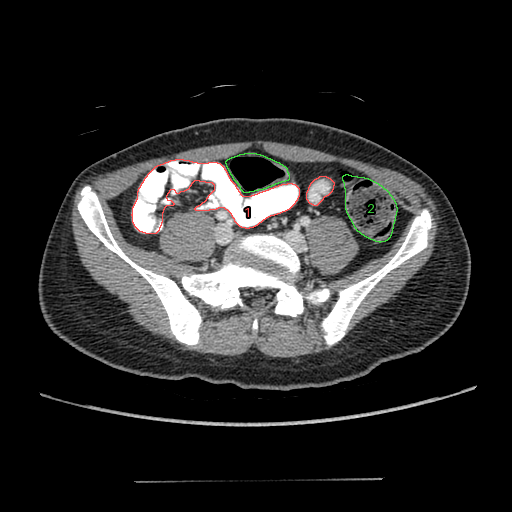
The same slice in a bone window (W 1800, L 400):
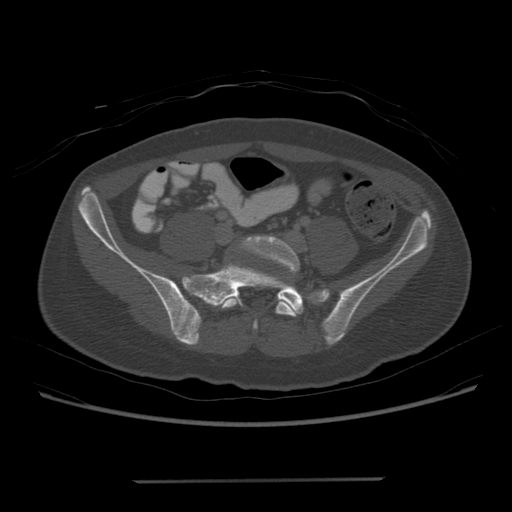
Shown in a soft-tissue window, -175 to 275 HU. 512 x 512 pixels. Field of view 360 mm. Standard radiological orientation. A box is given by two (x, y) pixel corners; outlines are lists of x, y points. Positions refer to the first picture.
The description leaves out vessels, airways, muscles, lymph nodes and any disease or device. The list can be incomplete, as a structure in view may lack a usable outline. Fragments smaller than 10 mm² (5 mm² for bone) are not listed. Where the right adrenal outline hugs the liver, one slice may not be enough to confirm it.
Axial CT, 15-year-old male, with intravenous and oral contrast.
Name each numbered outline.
1: small intestine
2: large intestine
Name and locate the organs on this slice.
Small intestine: outline (175, 159) (220, 163) (243, 196) (287, 183) (299, 188) (299, 196) (289, 209) (245, 228) (239, 226) (223, 207) (195, 210) (214, 189) (211, 182) (195, 180) (184, 191) (169, 191) (166, 197) (174, 204) (164, 208) (162, 222) (156, 233) (139, 231) (131, 215) (138, 188) (155, 166); outline (319, 176) (326, 176) (330, 178) (334, 182) (334, 185) (332, 191) (328, 195) (325, 196) (317, 205) (313, 205) (309, 203) (306, 199) (306, 192) (310, 183)
Large intestine: outline (244, 153) (260, 154) (279, 162) (287, 168) (289, 179) (263, 189) (243, 192) (230, 174) (225, 161) (231, 157); outline (345, 174) (368, 178) (378, 183) (394, 199) (397, 211) (391, 235) (387, 240) (375, 241) (361, 234) (354, 227) (345, 209) (345, 189) (342, 180) (342, 176)
Skeleton: outline (86, 186) (97, 196) (110, 233) (124, 254) (140, 267) (173, 281) (183, 296) (198, 311) (201, 321) (197, 330) (199, 334) (197, 343) (189, 345) (176, 338) (171, 331) (167, 312) (151, 284) (135, 268) (109, 249) (88, 227) (77, 208) (83, 197) (81, 191); outline (230, 263) (241, 268) (251, 268) (257, 272) (271, 275) (279, 281) (293, 286) (302, 297) (303, 310) (301, 313) (295, 316) (276, 313) (275, 309) (278, 302) (276, 295) (281, 289) (280, 287) (260, 285) (239, 287) (238, 296) (242, 304) (236, 303) (227, 308) (206, 303) (184, 288) (181, 280) (185, 275) (189, 277) (195, 274) (216, 272); outline (255, 235) (271, 235) (286, 243) (289, 243) (289, 246) (297, 256) (299, 268) (294, 273) (290, 271) (290, 269) (286, 265) (277, 263) (270, 258) (261, 256) (251, 250) (245, 249) (242, 246) (241, 241) (248, 236); (252, 320)-(257, 329); outline (323, 289) (327, 289) (329, 291) (329, 295) (324, 301) (313, 302) (311, 299) (309, 299) (310, 295) (313, 292) (321, 291); outline (424, 210) (427, 210) (431, 220) (431, 227) (427, 231) (427, 245) (381, 278) (359, 303) (344, 330) (343, 336) (332, 344) (327, 343) (325, 338) (327, 332) (322, 323) (339, 299) (340, 292) (369, 277) (387, 264) (405, 241) (413, 221)
Outer skin contour: outline (225, 118) (290, 118) (324, 124) (366, 138) (424, 172) (449, 201) (469, 249) (469, 287) (453, 324) (422, 350) (383, 363) (362, 377) (326, 387) (291, 391) (245, 389) (191, 377) (155, 379) (133, 375) (81, 353) (57, 336) (42, 315) (38, 279) (52, 225) (77, 176) (95, 162) (157, 134)